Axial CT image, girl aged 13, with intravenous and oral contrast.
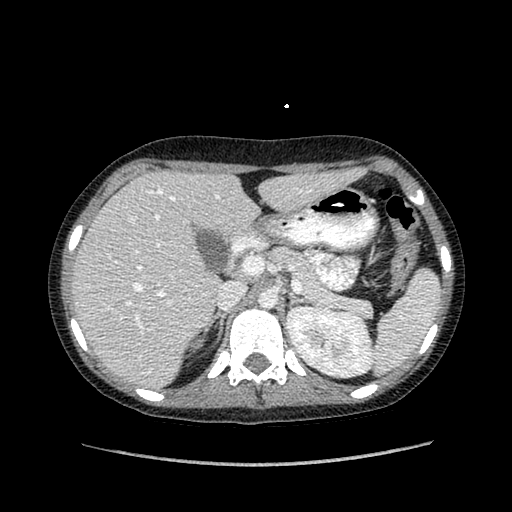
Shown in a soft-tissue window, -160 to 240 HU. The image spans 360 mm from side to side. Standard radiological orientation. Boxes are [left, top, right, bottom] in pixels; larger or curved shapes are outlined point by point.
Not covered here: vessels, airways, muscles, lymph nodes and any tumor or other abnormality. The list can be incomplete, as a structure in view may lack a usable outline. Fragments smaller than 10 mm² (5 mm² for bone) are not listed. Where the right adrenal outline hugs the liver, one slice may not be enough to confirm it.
Anatomy:
Liver: outline 163,169 233,174 261,213 254,223 235,233 205,222 191,226 189,235 197,260 206,272 220,279 215,305 205,323 187,342 173,379 161,387 145,387 118,376 91,347 76,312 73,273 84,236 107,200 133,179; outline 358,167 366,167 368,169 355,179 288,210 276,211 265,202 258,190 258,185 262,181 273,177 330,172
Right kidney: [191, 337, 204, 350]
Gallbladder: [192, 225, 229, 272]
Right adrenal gland: outline 218,311 223,311 226,313 226,315 223,319 223,330 221,336 215,343 220,325 219,318 217,318 213,322 205,334 203,334 203,332 209,321
Duodenum: outline 255,226 260,228 267,240 267,244 263,247 249,248 240,252 235,258 232,266 229,269 227,269 232,258 230,247 231,239 237,234
Spinal canal: [246, 354, 267, 372]
Stomach: outline 342,188 358,190 370,201 378,215 377,232 362,250 339,252 326,246 299,247 272,241 266,236 263,225 268,220 307,206
Pancreas: outline 276,246 290,248 303,255 310,264 319,283 330,292 341,297 369,302 372,308 371,317 368,319 351,311 311,303 303,294 302,286 294,273 288,267 275,263 271,259 270,250
Left kidney: outline 296,306 347,312 359,317 367,328 371,342 372,357 368,370 359,375 340,378 327,375 306,363 290,343 286,328 288,311
Left adrenal gland: [287, 294, 304, 307]
Small intestine: [303, 249, 358, 290]
Spleen: outline 419,268 431,270 439,279 440,297 437,309 426,331 407,358 394,369 376,375 373,371 373,363 378,323 404,294 412,276
Large intestine: outline 384,186 392,188 395,193 401,196 417,211 420,219 420,224 417,228 417,238 420,243 419,254 402,290 394,296 389,295 388,292 390,265 395,252 395,239 386,209 380,197 380,190
Skeleton: outline 77,226 81,226 82,228 81,235 75,247 70,249 68,246 70,237; outline 73,319 76,321 84,336 87,348 85,350 79,344 72,330 71,320; outline 139,388 157,392 161,394 163,397 157,401 148,400 143,398 136,391; outline 253,309 263,310 276,319 281,331 284,352 290,349 294,353 305,372 304,375 297,374 285,363 283,366 287,373 282,384 273,378 261,379 258,383 252,378 249,380 244,378 233,385 227,375 231,369 228,364 215,377 208,377 219,355 224,351 231,354 229,339 235,318 242,312 with a hole 253,351 263,353 272,363 259,375 252,373 242,364; outline 373,383 377,387 369,395 362,398 355,398 352,396 351,393 353,391; [410, 190, 423, 204]; outline 433,325 437,326 435,335 426,350 420,353 419,351 423,343 423,340 429,329; [440, 246, 450, 271]
Outer skin contour: outline 332,134 368,138 398,152 429,184 453,222 465,270 463,302 453,335 430,373 401,399 381,409 327,419 257,425 197,423 153,417 120,405 92,386 66,353 52,319 48,298 48,269 56,236 68,210 88,184 122,155 162,138 224,136 275,140